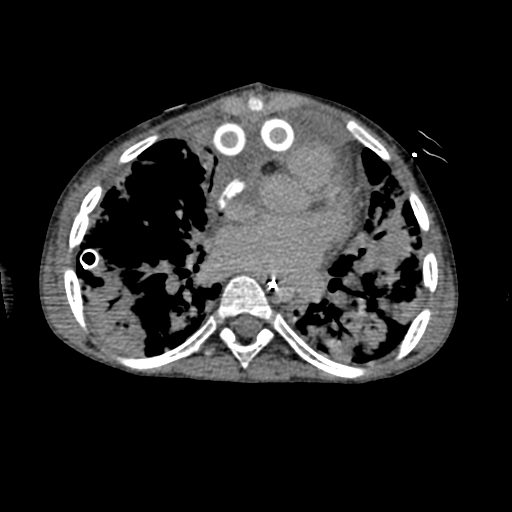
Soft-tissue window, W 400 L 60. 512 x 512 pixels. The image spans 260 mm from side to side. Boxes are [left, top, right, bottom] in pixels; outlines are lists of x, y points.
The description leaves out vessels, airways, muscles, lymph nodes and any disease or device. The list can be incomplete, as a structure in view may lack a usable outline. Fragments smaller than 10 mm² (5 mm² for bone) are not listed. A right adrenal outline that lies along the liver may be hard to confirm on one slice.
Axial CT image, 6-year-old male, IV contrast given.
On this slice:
Right lung: outline 167,139 183,141 183,156 190,153 197,158 203,171 199,186 203,193 206,220 201,227 192,225 188,230 189,237 185,242 189,252 182,266 189,272 186,277 181,277 175,271 176,266 167,259 160,259 154,265 144,262 139,269 146,276 164,274 165,291 171,296 181,295 183,302 168,312 169,335 183,331 194,319 198,325 179,344 166,346 160,353 149,355 146,352 148,335 134,310 139,297 124,282 120,267 109,261 99,247 85,244 86,237 108,218 102,206 106,194 114,190 119,198 127,201 130,198 127,183 133,176 132,165 146,149; [193, 285, 219, 307]; 34.8 cm²
Heart: outline 268,115 288,116 309,124 344,146 352,161 356,189 353,225 325,268 317,291 310,300 297,296 294,289 283,285 282,278 274,273 236,272 206,285 200,279 200,269 224,217 217,199 223,162 211,143 212,132 230,120 255,123; 53.7 cm²
Spinal canal: [232, 314, 258, 338]
Esophagus: [262, 275, 281, 293]
Left lung: outline 322,300 326,300 344,310 339,321 340,322 332,322 327,326 316,328 306,335 302,334 296,327 297,320 310,304 317,303; outline 358,253 367,269 386,271 414,255 418,259 422,276 421,286 415,296 400,309 399,317 408,325 402,340 383,357 362,363 354,359 356,351 360,348 364,351 374,348 384,335 384,326 380,320 361,308 350,307 350,298 344,291 332,292 327,287 327,269 330,263 340,254; 16.3 cm²
Bones: outline 67,270 71,270 78,280 82,303 82,317 84,323 83,326 76,319 67,298 64,284 64,275; outline 97,186 101,189 100,196 94,207 87,214 88,224 85,232 79,243 70,247 70,232 74,220 80,212 80,208 84,198 92,189; [120, 136, 156, 161]; outline 210,317 214,318 214,321 216,323 215,328 209,336 201,342 197,349 187,355 160,366 151,368 131,367 129,365 126,365 122,361 123,359 152,358 159,356 167,351 173,350 189,339 197,331 206,318 209,319; [219, 276, 271, 318]; outline 225,328 229,329 232,332 235,341 241,346 250,346 254,344 257,340 258,334 263,329 268,330 272,335 259,353 252,359 247,369 244,370 240,367 240,361 235,356 226,341 220,335; outline 277,315 279,315 289,328 316,353 336,363 360,369 362,370 362,373 354,377 337,376 324,371 306,360 275,328 274,321; outline 350,121 354,122 376,140 385,149 389,157 387,159 383,158 374,150 356,138 347,127; outline 425,310 427,310 430,314 428,322 421,337 406,354 401,357 398,357 402,343 412,322 420,313; [410, 193, 428, 230]; [423, 253, 437, 291]
Skin surface: outline 248,84 296,90 343,104 381,127 417,163 443,218 453,251 458,285 457,310 451,331 437,352 423,363 391,377 361,383 243,383 146,376 116,369 83,355 64,343 49,326 39,297 41,255 56,202 78,169 106,143 157,114